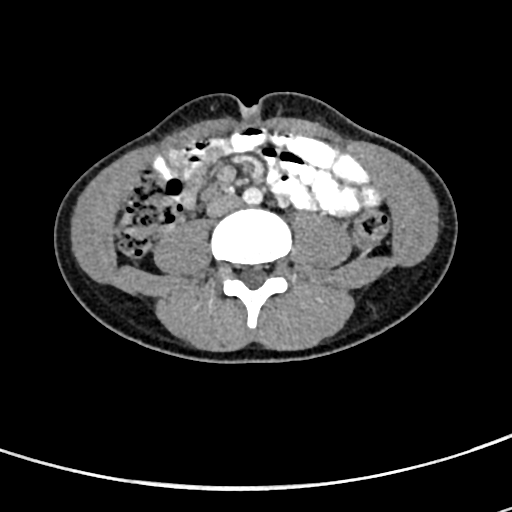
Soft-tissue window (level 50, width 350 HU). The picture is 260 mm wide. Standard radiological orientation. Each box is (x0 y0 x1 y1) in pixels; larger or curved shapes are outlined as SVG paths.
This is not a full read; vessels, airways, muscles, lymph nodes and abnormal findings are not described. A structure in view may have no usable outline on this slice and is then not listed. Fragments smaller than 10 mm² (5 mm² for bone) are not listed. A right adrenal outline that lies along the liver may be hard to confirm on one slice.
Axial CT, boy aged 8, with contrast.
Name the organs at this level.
Large bowel and small bowel.
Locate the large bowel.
Outline M148 167L155 168L166 180L177 178L182 182L181 200L185 219L165 230L143 257L133 258L117 249L113 237V223L134 179Z; (352 210 390 250).
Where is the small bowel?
Outline M251 125L311 136L342 149L369 172L379 190L380 204L360 211L351 220L298 210L287 199L270 191L266 182L267 162L256 152L246 150L224 155L209 166L204 177L207 185L216 180L217 171L227 164L235 169L236 178L221 185V197L188 212L182 196L185 183L177 176L163 177L154 166V160L181 140Z; (242 162 252 173).
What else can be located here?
Bone: outline M246 209H259L272 213L285 223L291 239V247L285 255L271 261L253 264L235 263L217 259L214 256L211 242L217 225L229 215Z; outline M272 277H282L285 280L287 287L284 291L273 293L267 297L259 308L256 325L251 328L247 324L248 313L245 304L236 295H227L224 292V282L227 279H235L243 283L248 289L256 290L261 287L266 280Z
Body surface (skin): outline M275 92H295L317 98L358 124L406 147L434 169L449 191L457 218L453 257L438 286L414 312L379 335L336 353L298 361H195L149 349L105 327L71 293L56 261L54 225L60 204L70 187L94 163L194 98L222 93L251 101Z